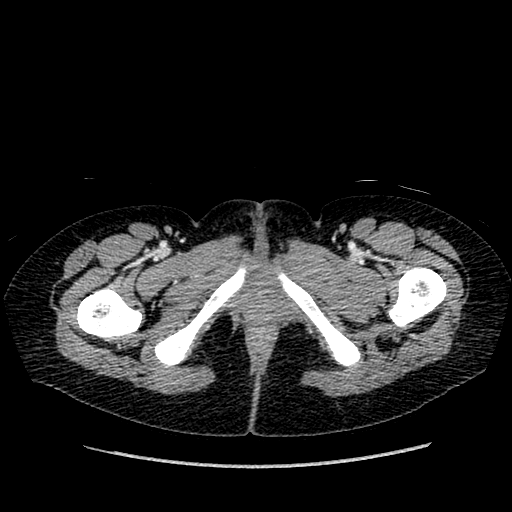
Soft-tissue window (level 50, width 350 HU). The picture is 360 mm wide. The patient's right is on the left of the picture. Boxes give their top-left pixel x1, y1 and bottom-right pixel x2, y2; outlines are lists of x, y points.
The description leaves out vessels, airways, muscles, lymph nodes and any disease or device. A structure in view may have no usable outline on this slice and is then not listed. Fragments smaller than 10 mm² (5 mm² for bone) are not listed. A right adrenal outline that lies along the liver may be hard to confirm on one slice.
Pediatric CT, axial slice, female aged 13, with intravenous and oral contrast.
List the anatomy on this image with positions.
[{"structure": "rectum", "location": ["outline [259, 327, 262, 327, 266, 331, 265, 343, 263, 349, 260, 352, 256, 349, 254, 343, 254, 332]"]},
{"structure": "right proximal femur", "location": ["outline [107, 289, 115, 292, 130, 308, 141, 313, 139, 324, 135, 330, 119, 335, 100, 336, 88, 333, 81, 327, 78, 321, 78, 311, 81, 302, 92, 294]"]},
{"structure": "left proximal femur", "location": ["outline [417, 269, 428, 269, 436, 273, 445, 285, 444, 296, 437, 305, 427, 312, 405, 324, 398, 325, 389, 314, 398, 300, 400, 279, 405, 273]"]},
{"structure": "other bones", "location": ["outline [240, 269, 244, 270, 241, 285, 224, 302, 224, 304, 199, 327, 183, 358, 175, 364, 165, 364, 161, 361, 156, 355, 155, 347, 161, 341, 188, 325, 200, 312, 212, 294]", "outline [282, 274, 304, 290, 311, 297, 327, 320, 357, 348, 359, 358, 355, 362, 349, 365, 344, 365, 335, 358, 334, 353, 320, 330, 284, 289, 283, 282, 280, 278]"]},
{"structure": "skin surface", "location": ["outline [363, 194, 404, 196, 447, 212, 477, 232, 510, 273, 510, 295, 495, 344, 483, 369, 469, 381, 416, 411, 352, 431, 308, 437, 186, 435, 135, 423, 81, 403, 42, 385, 28, 371, 12, 332, 4, 295, 25, 260, 70, 224, 105, 210, 144, 204, 168, 206, 191, 216, 201, 216, 216, 205, 234, 199, 280, 199, 317, 212, 334, 200]"]}]